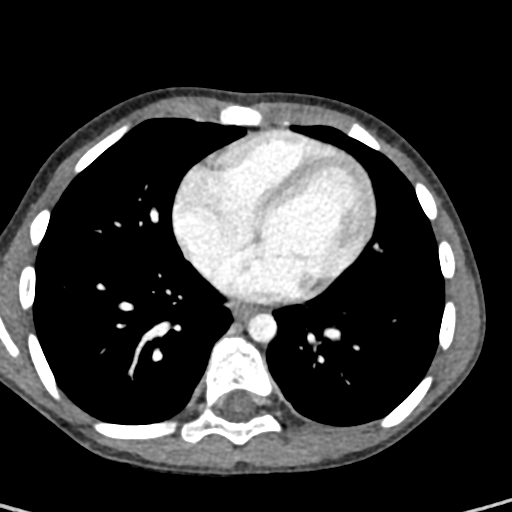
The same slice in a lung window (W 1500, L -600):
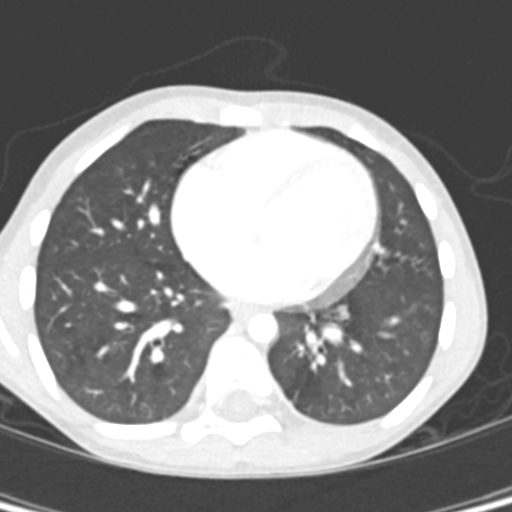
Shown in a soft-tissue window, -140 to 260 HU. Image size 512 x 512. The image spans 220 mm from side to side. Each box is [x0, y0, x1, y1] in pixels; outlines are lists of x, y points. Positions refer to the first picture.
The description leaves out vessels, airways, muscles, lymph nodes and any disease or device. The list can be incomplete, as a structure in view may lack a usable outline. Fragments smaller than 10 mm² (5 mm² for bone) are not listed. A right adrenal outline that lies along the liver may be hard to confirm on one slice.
CT, axial slice, 6-year-old boy, with contrast.
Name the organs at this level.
Spinal canal, right lung, left lung, heart and esophagus.
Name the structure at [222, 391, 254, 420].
Spinal canal.
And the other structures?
- Right lung: outline 164,118 236,126 244,130 243,134 210,151 186,169 175,188 169,214 171,233 181,255 222,298 219,304 229,311 231,320 213,342 201,376 178,411 150,423 115,423 83,409 56,380 34,320 36,261 52,213 74,179 131,130 147,120 with a hole 152,205 160,212 158,224 153,224 147,215 with a hole 121,299 132,302 136,308 132,312 120,311 115,304 with a hole 162,319 177,321 182,330 171,330 161,340 158,338 144,346 132,381 125,373 133,349 139,337 with a hole 156,345 162,348 164,359 154,364 149,356 151,348
- Left lung: outline 308,126 338,130 384,156 403,175 429,223 443,279 443,310 437,344 423,376 390,411 350,425 325,423 301,413 286,397 268,364 268,349 278,337 275,312 293,306 307,311 315,300 327,306 360,278 373,253 385,251 376,235 378,200 370,173 343,147 301,130 with a hole 328,323 334,323 342,330 342,340 338,344 328,340 322,342 318,352 326,362 313,370 311,363 315,355 305,342 304,329 307,326 319,337 321,328
- Heart: outline 270,130 293,132 348,155 366,174 374,201 371,230 357,254 317,293 288,303 252,302 224,294 190,261 173,226 178,190 197,164 237,140
- Esophagus: [232, 305, 256, 317]
- Skeleton: [0, 320, 18, 356]; [19, 267, 35, 308]; outline 30,335 33,335 36,338 51,371 58,395 58,397 56,398 47,390 35,368 28,345 28,339; [30, 210, 49, 244]; outline 124,126 126,127 126,129 119,138 108,146 85,167 79,171 76,171 75,167 77,163 88,150; [95, 423, 175, 439]; outline 206,409 210,410 215,416 232,423 247,423 254,418 269,415 277,422 279,430 260,432 251,436 241,444 234,443 219,433 208,433 195,442 185,440 182,436 183,427 197,420; outline 226,337 241,338 259,353 271,389 268,394 259,395 244,388 234,388 223,393 209,406 206,397 207,372 215,346; [221, 106, 261, 124]; [349, 124, 379, 149]; outline 428,377 431,378 429,387 415,407 397,424 387,427 382,425 384,419 405,400 423,380; [416, 184, 436, 219]; [439, 242, 454, 277]; [439, 302, 455, 348]
- Outer skin contour: outline 171,87 301,93 349,104 376,117 399,134 421,156 443,186 463,226 477,265 485,308 483,342 475,363 460,385 422,422 390,446 351,465 317,473 208,477 155,472 97,456 1,386 1,226 12,215 44,162 76,130 125,100